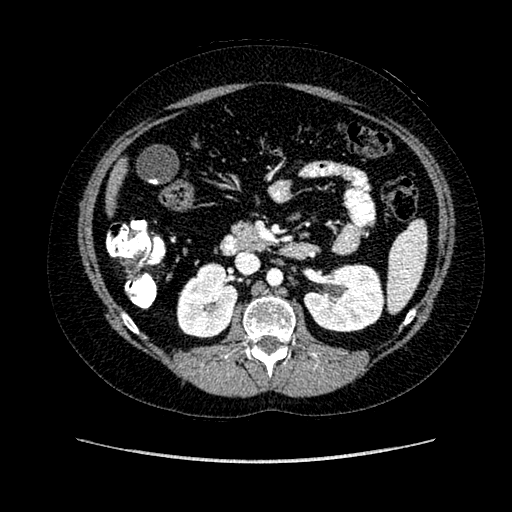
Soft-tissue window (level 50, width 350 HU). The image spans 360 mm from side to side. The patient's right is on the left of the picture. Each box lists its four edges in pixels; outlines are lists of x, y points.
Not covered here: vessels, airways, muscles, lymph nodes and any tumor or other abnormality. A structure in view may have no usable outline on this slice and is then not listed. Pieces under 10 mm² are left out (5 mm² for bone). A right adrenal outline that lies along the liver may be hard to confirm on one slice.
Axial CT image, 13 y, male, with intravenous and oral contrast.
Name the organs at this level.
Large intestine, liver, gallbladder, small intestine, right kidney, duodenum, pancreas, spinal canal, left kidney and spleen.
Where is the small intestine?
At left=150, top=235, right=168, bottom=263; left=266, top=176, right=293, bottom=204; outline (320, 158) (335, 159) (361, 166) (367, 170) (373, 181) (373, 195) (378, 205) (378, 227) (374, 233) (362, 239) (352, 254) (339, 256) (329, 252) (335, 237) (350, 220) (342, 204) (342, 192) (349, 183) (336, 178) (299, 177) (296, 173) (303, 165); left=309, top=243, right=321, bottom=250.
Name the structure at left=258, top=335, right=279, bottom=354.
Spinal canal.
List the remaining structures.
- Large intestine: outline (135, 215) (147, 218) (149, 226) (151, 248) (143, 272) (151, 278) (157, 291) (151, 307) (140, 306) (130, 299) (125, 288) (128, 275) (122, 265) (108, 253) (104, 240) (104, 233) (109, 224); left=155, top=168, right=196, bottom=211; left=185, top=133, right=205, bottom=151; outline (351, 114) (362, 118) (375, 129) (385, 131) (390, 135) (392, 146) (386, 155) (373, 155) (371, 159) (360, 155) (351, 155) (346, 150) (342, 135) (338, 131) (330, 129) (325, 125) (328, 122); left=381, top=165, right=421, bottom=220
- Liver: outline (122, 155) (128, 158) (128, 169) (119, 187) (113, 211) (111, 215) (108, 216) (105, 202) (106, 186) (114, 164)
- Gallbladder: left=136, top=144, right=178, bottom=184
- Right kidney: outline (211, 262) (220, 264) (224, 268) (225, 281) (235, 289) (237, 294) (229, 323) (222, 331) (212, 336) (184, 333) (180, 329) (177, 317) (180, 293) (199, 269)
- Duodenum: left=220, top=234, right=239, bottom=255; left=276, top=242, right=308, bottom=259
- Pancreas: outline (237, 222) (249, 222) (253, 224) (258, 229) (258, 237) (260, 239) (268, 240) (272, 243) (270, 245) (265, 246) (262, 250) (243, 250) (241, 248) (238, 236) (231, 230) (232, 225)
- Left kidney: outline (350, 264) (370, 266) (376, 271) (383, 297) (381, 313) (373, 323) (360, 329) (351, 331) (328, 329) (312, 316) (304, 302) (304, 296) (308, 292) (316, 292) (332, 301) (338, 299) (344, 287) (334, 283) (332, 273)
- Spleen: outline (415, 219) (424, 219) (427, 223) (425, 265) (410, 299) (399, 312) (392, 315) (388, 310) (386, 300) (388, 253) (396, 237)
- Skeleton: left=122, top=314, right=137, bottom=332; left=244, top=297, right=295, bottom=340; outline (254, 347) (261, 350) (267, 355) (272, 354) (280, 348) (286, 348) (287, 351) (285, 357) (278, 359) (274, 362) (271, 374) (269, 374) (265, 364) (262, 361) (253, 356) (248, 356) (246, 350) (253, 349); left=404, top=310, right=415, bottom=323
- Outer skin contour: outline (237, 44) (315, 48) (338, 54) (387, 76) (424, 110) (458, 157) (471, 182) (481, 216) (485, 248) (483, 286) (477, 308) (449, 356) (426, 379) (396, 399) (332, 417) (306, 417) (276, 410) (225, 420) (191, 417) (146, 405) (110, 386) (79, 356) (58, 323) (48, 289) (46, 254) (56, 198) (74, 159) (117, 104) (147, 78) (188, 56)